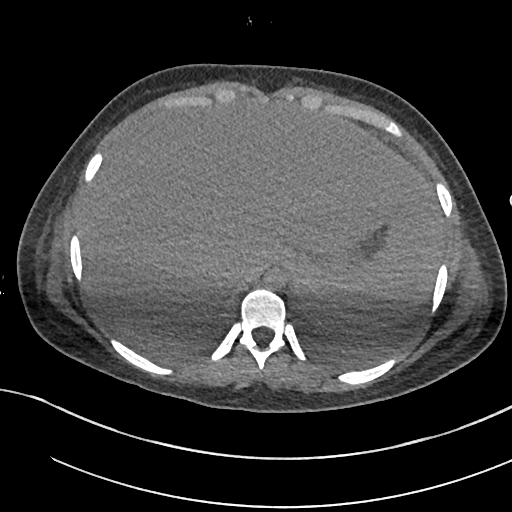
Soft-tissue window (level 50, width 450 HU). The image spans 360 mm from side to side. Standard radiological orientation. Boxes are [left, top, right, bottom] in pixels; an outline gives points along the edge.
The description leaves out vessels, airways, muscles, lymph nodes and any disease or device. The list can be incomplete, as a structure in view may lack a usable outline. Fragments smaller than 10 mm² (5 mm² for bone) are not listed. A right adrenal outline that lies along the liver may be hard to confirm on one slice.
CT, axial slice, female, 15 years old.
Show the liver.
Outline 252,103 308,108 371,135 409,163 431,190 439,207 431,203 411,207 351,245 319,252 286,246 281,251 283,257 239,290 235,317 224,338 206,358 189,365 156,361 132,349 107,329 87,299 78,230 88,191 108,150 141,121 182,108; 282.1 cm².
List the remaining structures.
- Spinal canal: outline 259,327 266,327 273,331 273,336 268,343 258,343 253,338 252,331
- Esophagus: outline 288,247 296,247 303,249 306,253 306,257 300,260 286,257 282,253; 1.3 cm²
- Spleen: outline 426,205 433,207 441,217 444,245 429,301 417,325 399,339 374,344 338,345 311,335 305,329 292,299 294,264 310,259 333,274 353,272 373,256 398,218; 64.8 cm²
- Stomach: outline 358,245 362,245 366,248 368,252 368,259 359,267 345,273 334,273 312,258 312,254 315,253 336,251; 5.3 cm²
- Bones: outline 74,236 77,238 80,249 81,272 79,278 74,273 70,257 70,245 72,238; outline 97,154 101,156 101,162 91,179 87,180 85,176 86,169 91,159; outline 112,341 120,343 156,366 166,370 170,370 170,372 160,374 148,371 137,366 120,354 114,347; outline 170,95 193,95 196,97 204,96 209,100 209,103 203,106 199,104 171,104 166,101 166,98; outline 256,290 271,292 283,302 285,314 283,327 287,325 292,327 304,359 300,359 296,355 286,334 283,332 281,336 283,345 270,353 264,360 263,367 260,368 247,346 240,342 244,332 242,329 233,340 229,350 220,358 212,359 213,353 232,327 235,324 240,325 242,323 242,303 250,293 with a hole 262,324 272,327 275,331 270,348 264,352 253,348 255,342 251,336 251,329; [216, 91, 233, 102]; [259, 95, 267, 103]; [287, 94, 293, 100]; outline 308,96 317,97 320,100 320,104 316,109 311,110 302,104 302,100; outline 329,104 337,106 347,105 358,107 362,110 390,121 397,127 399,135 353,115 345,113 328,113 326,111 326,107; outline 390,360 393,360 393,363 389,369 381,375 369,381 351,384 342,381 339,378 343,374 349,372 360,372 368,370; outline 443,265 445,266 447,272 446,285 439,303 433,310 434,289 439,269; outline 438,184 441,184 447,190 451,198 452,205 448,215 445,213 437,194
- Skin surface: outline 186,64 263,64 328,70 386,88 418,110 461,165 501,255 510,293 501,326 493,340 460,369 416,391 368,405 313,413 216,409 160,395 101,373 45,341 28,318 16,276 20,236 36,197 74,141 117,94 145,76